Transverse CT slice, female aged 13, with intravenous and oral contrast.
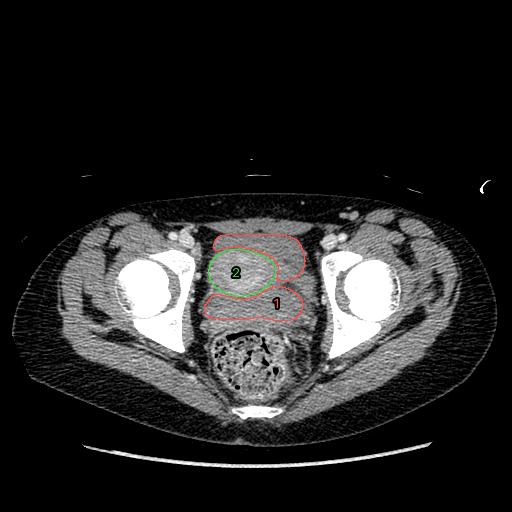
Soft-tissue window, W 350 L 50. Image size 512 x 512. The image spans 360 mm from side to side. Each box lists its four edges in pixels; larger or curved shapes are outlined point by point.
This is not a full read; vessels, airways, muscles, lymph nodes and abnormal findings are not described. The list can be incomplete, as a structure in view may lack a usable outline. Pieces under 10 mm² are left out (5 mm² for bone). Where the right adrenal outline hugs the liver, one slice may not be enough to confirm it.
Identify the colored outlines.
1: urinary bladder
2: uterus and cervix
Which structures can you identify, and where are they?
Urinary bladder: outline (272, 286) (288, 288) (301, 298) (303, 306) (297, 317) (290, 320) (273, 320) (262, 317) (218, 319) (209, 317) (204, 311) (204, 305) (214, 294) (245, 299) (255, 296); outline (225, 234) (279, 234) (290, 236) (299, 242) (303, 250) (305, 260) (303, 270) (292, 279) (278, 281) (276, 279) (278, 266) (271, 257) (264, 253) (238, 246) (215, 250) (213, 248) (215, 239). Rectum: outline (249, 325) (272, 331) (285, 347) (291, 380) (287, 387) (270, 401) (252, 402) (238, 398) (219, 380) (212, 366) (211, 347) (215, 338) (227, 330). Uterus and cervix: outline (229, 249) (248, 250) (267, 257) (275, 265) (273, 279) (262, 290) (243, 296) (230, 295) (216, 288) (209, 278) (209, 265) (217, 254). Right femoral head at outline (135, 261) (153, 262) (159, 265) (167, 276) (169, 299) (160, 310) (148, 316) (136, 316) (126, 313) (118, 303) (115, 293) (115, 282) (119, 273) (124, 267). Left femoral head: outline (368, 260) (379, 260) (389, 264) (394, 268) (399, 279) (399, 303) (392, 314) (381, 320) (369, 320) (356, 315) (349, 306) (350, 300) (345, 292) (345, 279) (349, 272) (358, 264). Other bones at outline (170, 249) (181, 251) (193, 258) (194, 261) (194, 272) (181, 320) (184, 347) (184, 350) (181, 352) (168, 348) (147, 337) (139, 332) (133, 324) (133, 320) (136, 317) (148, 317) (159, 311) (163, 313) (174, 308) (177, 304) (181, 292) (178, 275) (165, 264) (150, 256); outline (247, 406) (264, 406) (269, 408) (279, 407) (281, 408) (281, 412) (276, 414) (272, 418) (264, 415) (259, 417) (250, 415) (246, 418) (242, 418) (232, 411) (235, 407) (243, 408); outline (340, 251) (357, 253) (362, 258) (359, 263) (355, 263) (345, 270) (340, 270) (335, 277) (334, 295) (337, 306) (346, 314) (355, 315) (369, 321) (376, 321) (380, 328) (369, 339) (339, 355) (330, 357) (329, 352) (333, 337) (333, 314) (323, 280) (321, 262) (325, 256). The skin surface is at outline (238, 192) (299, 192) (370, 198) (434, 218) (458, 231) (480, 257) (491, 281) (497, 306) (494, 336) (479, 364) (454, 389) (400, 418) (356, 435) (284, 449) (219, 445) (159, 431) (65, 395) (40, 383) (30, 374) (14, 338) (14, 313) (32, 274) (57, 244) (81, 227) (131, 204).